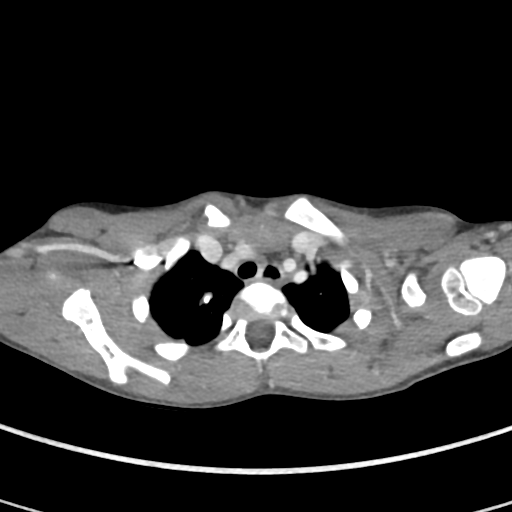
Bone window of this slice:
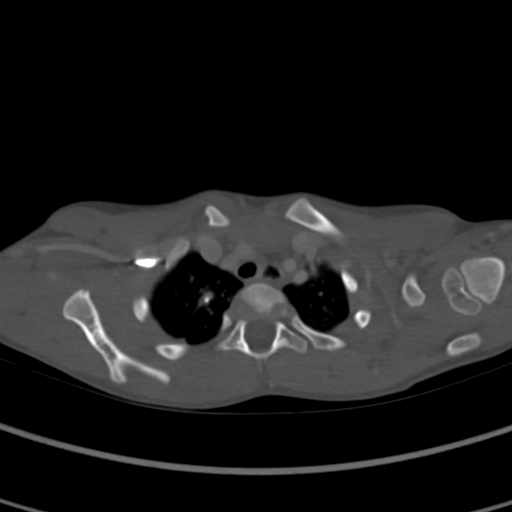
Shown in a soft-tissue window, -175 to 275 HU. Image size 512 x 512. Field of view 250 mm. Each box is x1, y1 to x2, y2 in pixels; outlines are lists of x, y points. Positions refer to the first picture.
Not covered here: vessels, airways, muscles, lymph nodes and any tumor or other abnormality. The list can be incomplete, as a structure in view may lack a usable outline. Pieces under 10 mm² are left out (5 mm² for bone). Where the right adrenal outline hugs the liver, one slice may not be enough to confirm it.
Axial CT image, boy aged 5, contrast given.
On this slice:
Vertebral canal at x1=246 y1=320 x2=275 y2=350. The right lung is at outline [190, 252, 196, 252, 208, 264, 232, 274, 242, 284, 222, 313, 217, 332, 201, 343, 190, 343, 184, 337, 175, 337, 166, 332, 150, 306, 156, 285] with a hole [204, 289, 211, 290, 214, 297, 206, 306, 199, 307, 197, 301]. Left lung: outline [321, 265, 327, 266, 338, 274, 345, 290, 348, 307, 347, 316, 328, 331, 320, 331, 306, 324, 283, 291, 289, 284, 298, 286, 316, 276]. Esophagus at x1=259 y1=261 x2=284 y2=283. Bone: outline [80, 288, 89, 290, 105, 332, 111, 340, 132, 358, 165, 371, 170, 378, 166, 384, 129, 365, 124, 370, 126, 377, 124, 383, 115, 382, 110, 378, 104, 359, 91, 346, 80, 327, 67, 320, 62, 314, 64, 302]; x1=132 y1=296 x2=148 y2=322; x1=155 y1=343 x2=187 y2=360; x1=163 y1=238 x2=189 y2=268; x1=205 y1=205 x2=229 y2=227; outline [239, 319, 244, 319, 246, 321, 244, 337, 249, 348, 253, 352, 261, 353, 267, 351, 270, 348, 275, 336, 275, 323, 277, 321, 280, 321, 290, 331, 303, 339, 307, 343, 306, 350, 304, 352, 300, 352, 290, 347, 281, 347, 265, 359, 262, 358, 258, 360, 236, 349, 219, 349, 217, 346, 218, 344, 227, 337]; x1=222 y1=314 x2=231 y2=329; x1=240 y1=282 x2=284 y2=314; x1=280 y1=309 x2=286 y2=315; outline [300, 198, 304, 198, 312, 206, 321, 212, 341, 232, 342, 237, 340, 239, 337, 239, 330, 235, 321, 234, 287, 218, 285, 216, 285, 213, 288, 208, 296, 200]; outline [294, 315, 296, 315, 304, 325, 312, 330, 322, 334, 329, 334, 335, 336, 341, 339, 345, 343, 345, 345, 339, 349, 331, 351, 326, 349, 315, 348, 311, 341, 292, 325, 291, 321]; x1=341 y1=270 x2=358 y2=293; x1=353 y1=308 x2=371 y2=329; x1=402 y1=274 x2=425 y2=307; outline [484, 256, 497, 257, 505, 265, 505, 273, 499, 291, 495, 299, 490, 303, 480, 300, 481, 308, 477, 313, 466, 315, 458, 312, 448, 301, 448, 297, 442, 287, 442, 278, 449, 268, 454, 268, 459, 272, 460, 266, 464, 261]; x1=446 y1=333 x2=480 y2=355. The body surface (skin) is at outline [214, 190, 260, 197, 313, 194, 369, 207, 415, 204, 440, 208, 477, 222, 509, 220, 510, 350, 449, 369, 400, 391, 367, 399, 324, 401, 267, 394, 221, 407, 195, 408, 127, 399, 1, 345, 1, 248, 16, 242, 55, 212, 72, 204, 158, 205].